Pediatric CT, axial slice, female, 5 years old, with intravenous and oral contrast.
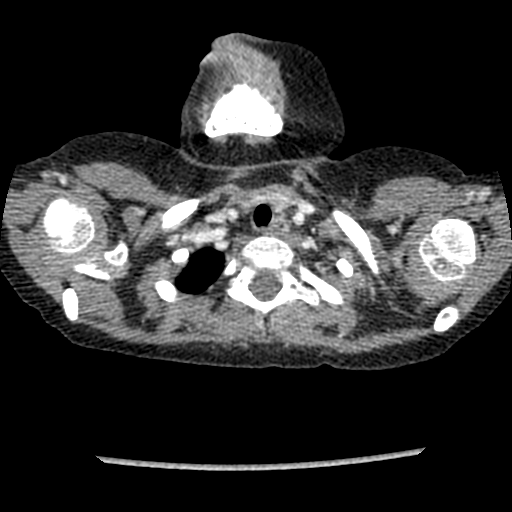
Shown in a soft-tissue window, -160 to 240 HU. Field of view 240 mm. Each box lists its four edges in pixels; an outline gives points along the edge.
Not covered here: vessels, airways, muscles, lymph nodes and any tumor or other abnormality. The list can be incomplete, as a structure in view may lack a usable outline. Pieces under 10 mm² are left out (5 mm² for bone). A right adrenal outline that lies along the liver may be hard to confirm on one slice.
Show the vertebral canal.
Outline (265, 271) (273, 272) (277, 276) (278, 290) (271, 297) (267, 299) (261, 299) (256, 297) (252, 293) (251, 285) (254, 277).
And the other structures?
Right lung: outline (202, 250) (214, 250) (221, 255) (221, 270) (218, 275) (200, 291) (195, 293) (185, 291) (179, 287) (178, 279) (187, 268) (193, 257)
Esophagus: left=263, top=217, right=289, bottom=236
Bone: outline (57, 199) (66, 200) (70, 206) (84, 208) (91, 218) (93, 223) (93, 237) (78, 251) (70, 253) (58, 251) (55, 248) (56, 244) (53, 240) (60, 240) (60, 235) (58, 234) (55, 237) (52, 237) (45, 230) (44, 217) (46, 211) (50, 204); left=62, top=288, right=78, bottom=319; left=75, top=263, right=109, bottom=279; left=104, top=244, right=127, bottom=265; left=156, top=280, right=175, bottom=301; outline (187, 200) (197, 200) (194, 210) (178, 224) (173, 225) (171, 227) (165, 227) (163, 225) (163, 215) (172, 206); left=172, top=248, right=188, bottom=262; outline (244, 84) (251, 91) (256, 91) (261, 97) (268, 97) (268, 103) (273, 107) (274, 112) (278, 114) (281, 121) (279, 131) (271, 136) (260, 136) (246, 132) (209, 136) (205, 132) (205, 125) (211, 117) (216, 103) (235, 86); left=227, top=262, right=233, bottom=272; outline (301, 266) (332, 286) (339, 294) (341, 301) (335, 304) (331, 303) (322, 299) (320, 293) (316, 291) (318, 296) (318, 303) (316, 305) (297, 298) (290, 302) (276, 305) (267, 311) (262, 311) (234, 299) (228, 293) (233, 286) (232, 280) (244, 267) (254, 271) (247, 288) (260, 301) (270, 301) (277, 295) (283, 286) (282, 272) (287, 272) (293, 276) (303, 287) (314, 290) (315, 288) (310, 283) (302, 279) (300, 272); outline (260, 237) (273, 237) (286, 244) (293, 254) (290, 259) (290, 263) (286, 266) (283, 264) (277, 268) (259, 267) (256, 265) (252, 261) (252, 259) (246, 256) (243, 252) (245, 247) (251, 241); outline (335, 212) (341, 212) (351, 218) (365, 232) (368, 238) (373, 259) (375, 261) (376, 269) (374, 271) (358, 248) (346, 235) (336, 221) (334, 214); left=336, top=258, right=352, bottom=277; outline (446, 219) (464, 221) (471, 228) (474, 236) (475, 259) (468, 264) (464, 263) (462, 265) (464, 270) (461, 277) (441, 280) (431, 273) (419, 249) (420, 243) (425, 238) (432, 239) (430, 235) (432, 228) (439, 221); left=434, top=307, right=457, bottom=331
Body surface (skin): outline (236, 33) (292, 42) (307, 48) (321, 61) (341, 107) (344, 142) (349, 149) (378, 146) (415, 148) (440, 156) (463, 169) (487, 173) (499, 183) (510, 208) (510, 294) (479, 326) (443, 353) (411, 365) (371, 371) (331, 367) (229, 368) (133, 357) (74, 343) (47, 323) (1, 278) (1, 208) (19, 168) (75, 138) (93, 133) (124, 131) (158, 139) (171, 138) (178, 129) (184, 102) (207, 51) (221, 37)